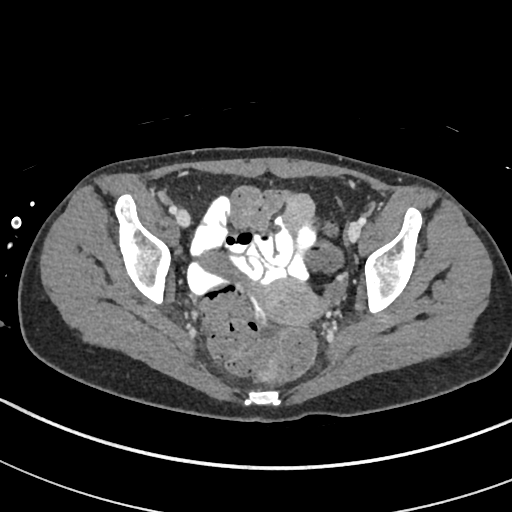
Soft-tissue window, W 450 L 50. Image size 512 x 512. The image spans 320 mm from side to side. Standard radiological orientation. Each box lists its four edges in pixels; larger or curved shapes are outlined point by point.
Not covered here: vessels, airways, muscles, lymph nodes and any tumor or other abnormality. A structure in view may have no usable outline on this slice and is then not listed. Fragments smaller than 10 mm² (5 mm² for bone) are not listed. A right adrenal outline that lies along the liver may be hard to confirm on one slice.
Axial CT, 16-year-old girl, contrast given.
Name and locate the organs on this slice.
- Small intestine: outline (241, 185) (253, 185) (265, 191) (288, 189) (307, 192) (313, 199) (319, 221) (317, 238) (302, 255) (309, 279) (304, 281) (285, 276) (272, 280) (261, 289) (261, 306) (275, 327) (268, 330) (259, 326) (248, 296) (232, 281) (210, 287) (198, 295) (189, 290) (186, 282) (190, 244) (196, 227) (218, 196) (229, 195)
- Large intestine: outline (229, 283) (247, 298) (257, 328) (263, 332) (275, 333) (274, 383) (258, 383) (233, 375) (218, 365) (204, 346) (199, 315) (200, 297) (208, 290); outline (319, 238) (324, 238) (334, 243) (342, 250) (344, 254) (343, 266) (337, 272) (331, 275) (323, 275) (310, 271) (304, 260) (304, 254); outline (327, 219) (332, 219) (336, 222) (339, 229) (338, 237) (330, 238) (325, 236) (321, 232) (321, 226)
- Rectum: outline (285, 327) (307, 327) (312, 329) (315, 332) (317, 339) (317, 350) (315, 359) (306, 372) (291, 381) (281, 382) (278, 379) (279, 362) (277, 336) (278, 331)
- Uterus and cervix: outline (281, 279) (295, 279) (308, 285) (321, 301) (322, 313) (320, 316) (309, 323) (300, 325) (286, 325) (274, 321) (263, 307) (261, 294) (268, 285)
- Gonad (ovary): outline (342, 273) (347, 275) (347, 289) (340, 303) (337, 306) (333, 307) (328, 305) (324, 301) (323, 294) (329, 284) (339, 274)
- Bones: outline (124, 194) (129, 194) (134, 201) (140, 223) (165, 244) (170, 254) (170, 263) (165, 275) (160, 303) (151, 300) (138, 289) (125, 267) (119, 245) (120, 224) (115, 212) (116, 203); outline (268, 391) (277, 392) (277, 398) (279, 400) (278, 404) (275, 405) (271, 402) (256, 403) (254, 401) (248, 404) (245, 403) (245, 401) (250, 398) (250, 392); outline (411, 207) (415, 208) (421, 215) (412, 271) (401, 292) (383, 309) (372, 312) (368, 306) (365, 279) (366, 261) (372, 253) (390, 242) (400, 232) (404, 216) (408, 208)
- Skin surface: outline (218, 146) (236, 149) (250, 146) (316, 148) (414, 174) (440, 186) (487, 231) (510, 264) (510, 356) (486, 377) (426, 401) (353, 417) (311, 416) (285, 423) (224, 421) (151, 407) (75, 381) (43, 363) (29, 349) (20, 331) (18, 284) (28, 251) (54, 209) (81, 180) (108, 164)